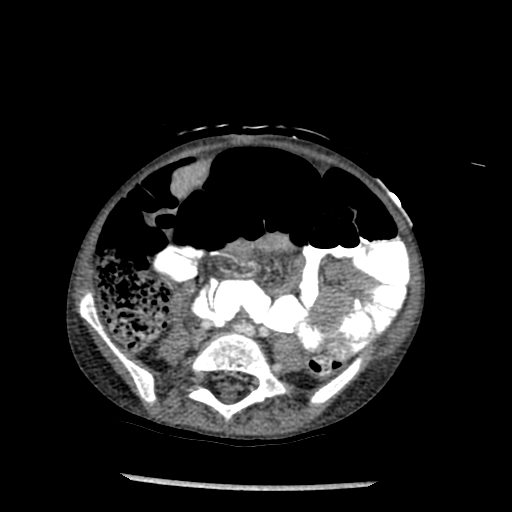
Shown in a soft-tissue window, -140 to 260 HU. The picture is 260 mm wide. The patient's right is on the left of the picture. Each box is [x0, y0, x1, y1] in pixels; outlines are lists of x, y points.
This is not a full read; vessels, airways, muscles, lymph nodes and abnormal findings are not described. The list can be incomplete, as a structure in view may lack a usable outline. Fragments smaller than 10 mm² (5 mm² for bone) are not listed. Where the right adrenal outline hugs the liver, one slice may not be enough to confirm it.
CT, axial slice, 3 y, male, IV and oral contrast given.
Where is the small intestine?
Outline 270,234 287,236 291,243 301,248 316,249 342,247 352,250 364,242 401,240 408,265 403,305 374,340 348,357 329,352 307,352 292,334 277,333 248,319 234,320 195,345 176,311 174,293 178,284 155,268 156,256 168,246 217,253 238,240 252,243.
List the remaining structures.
- Large intestine: outline 243,146 267,146 293,152 306,159 323,176 335,164 347,169 385,204 397,226 398,236 385,240 360,239 351,248 341,245 322,248 311,244 298,245 286,232 277,230 252,240 240,237 212,251 190,245 165,245 154,255 151,267 169,290 175,319 161,339 147,349 130,351 119,346 104,327 94,287 94,249 108,214 144,176 182,159 191,161 172,173 167,188 176,200 187,200 205,187 214,158 220,151; [304, 354, 346, 377]
- Liver: [170, 159, 211, 199]
- Bones: outline 88,294 91,295 93,301 92,305 97,316 97,321 101,326 101,329 105,336 127,360 145,370 151,375 153,379 153,393 155,397 153,400 147,401 140,394 134,378 125,364 98,331 80,313 80,304; outline 231,334 248,338 257,345 270,373 284,387 285,391 266,396 261,401 254,401 227,418 211,405 189,395 202,388 210,392 222,404 231,405 241,401 259,387 260,380 252,373 221,368 198,370 193,366 196,359 212,342; outline 356,360 359,360 359,366 356,372 342,387 322,402 312,401 313,396 320,389 349,369
- Skin surface: outline 215,134 293,136 333,150 393,196 417,241 424,268 424,302 417,330 405,355 374,397 349,416 321,429 281,439 236,440 159,425 122,409 103,395 82,372 70,347 66,324 68,286 78,252 92,228 123,191 164,155 189,140